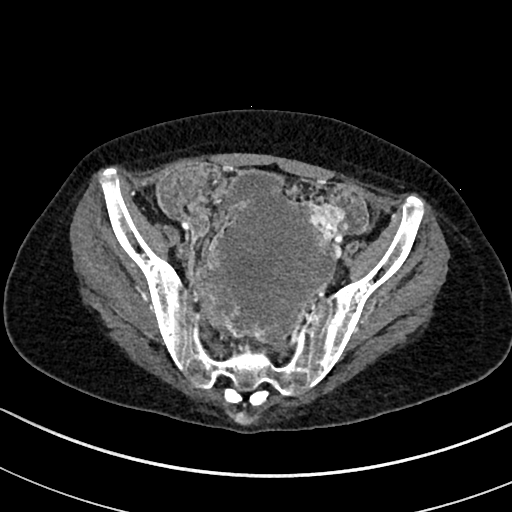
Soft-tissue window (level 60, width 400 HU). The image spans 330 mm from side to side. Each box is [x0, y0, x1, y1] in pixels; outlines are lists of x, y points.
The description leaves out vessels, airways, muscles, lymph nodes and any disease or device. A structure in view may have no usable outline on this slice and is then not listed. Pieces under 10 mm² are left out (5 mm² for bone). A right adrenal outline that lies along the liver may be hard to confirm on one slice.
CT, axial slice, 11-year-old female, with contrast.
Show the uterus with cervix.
Outline 273,193 294,202 339,207 343,219 333,238 335,267 328,284 317,293 284,339 261,343 235,333 217,309 206,282 204,259 215,236 242,207.
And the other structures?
- Large bowel: outline 198,281 201,281 204,284 211,295 215,310 222,318 225,324 223,327 217,327 207,319 202,309 198,293 196,290 196,282
- Bladder: outline 246,169 259,170 275,174 281,178 283,184 277,191 260,195 234,207 227,208 224,205 224,199 228,188 235,177 241,171
- Bone: outline 116,179 119,182 122,199 138,233 148,247 173,268 179,278 180,284 176,290 178,307 174,312 177,328 175,334 178,340 174,350 181,369 174,361 160,332 146,277 114,233 102,183 108,181 114,184; [103, 168, 115, 177]; outline 194,329 196,329 197,338 204,353 215,362 224,362 233,357 237,357 249,352 252,355 262,354 270,364 257,370 244,368 240,370 237,367 234,368 226,366 223,369 226,372 233,375 235,381 228,375 218,373 215,376 215,379 211,386 208,388 204,387 211,380 212,372 218,370 219,368 213,364 211,364 209,368 206,368 205,364 197,357 199,352 194,339; [225, 389, 241, 402]; [250, 391, 267, 405]; outline 263,377 266,377 274,381 281,389 288,391 290,393 281,393 269,381 264,380 256,384; outline 303,329 305,330 303,333 303,347 295,361 294,367 300,368 302,370 305,369 307,371 298,371 294,369 287,373 285,371 276,371 273,369 272,367 283,368 293,359 298,346 298,341 296,339 293,340 299,336; outline 410,196 420,200 423,213 406,258 395,272 367,297 340,356 327,373 311,386 310,384 324,370 320,362 326,353 327,328 338,310 338,300 333,296 343,287 367,275 384,256 398,230 403,207
- Body surface (skin): outline 242,109 284,110 334,118 406,150 435,169 463,199 510,277 510,355 481,380 408,409 335,427 255,434 204,427 114,405 55,381 32,367 15,349 1,323 1,292 24,238 74,168 91,151 124,134 187,116